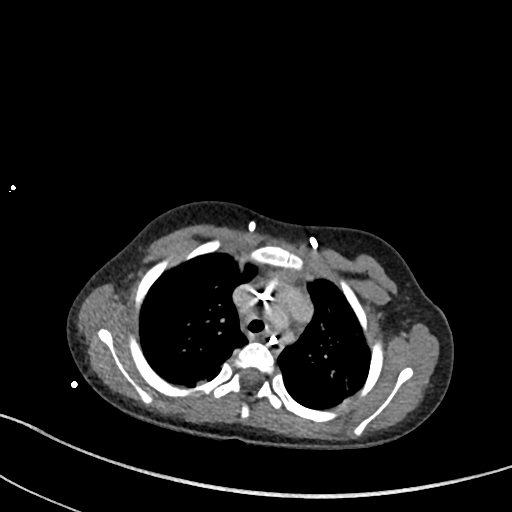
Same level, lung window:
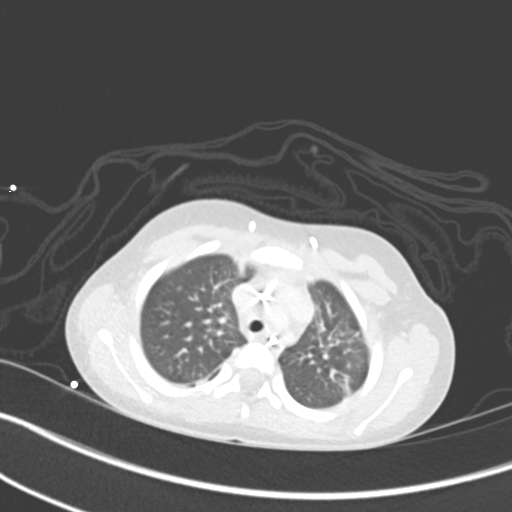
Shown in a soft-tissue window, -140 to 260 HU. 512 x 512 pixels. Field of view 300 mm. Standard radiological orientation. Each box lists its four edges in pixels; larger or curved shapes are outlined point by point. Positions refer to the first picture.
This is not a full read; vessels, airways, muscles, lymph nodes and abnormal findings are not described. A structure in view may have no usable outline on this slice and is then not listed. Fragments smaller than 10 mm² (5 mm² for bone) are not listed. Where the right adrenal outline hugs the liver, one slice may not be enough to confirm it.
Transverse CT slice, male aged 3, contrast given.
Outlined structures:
- Spinal canal: left=239, top=367, right=264, bottom=392
- Right lung: outline (207, 254) (226, 254) (241, 276) (248, 266) (255, 272) (249, 280) (238, 283) (231, 290) (239, 331) (246, 341) (235, 347) (217, 366) (218, 371) (213, 377) (206, 375) (190, 386) (169, 381) (150, 364) (140, 338) (140, 313) (150, 289) (163, 274)
- Left lung: outline (317, 280) (330, 282) (341, 293) (359, 325) (369, 354) (367, 374) (361, 386) (351, 391) (349, 377) (344, 373) (341, 386) (345, 394) (338, 403) (328, 407) (307, 407) (299, 403) (288, 392) (278, 362) (284, 349) (300, 338) (316, 315) (318, 307) (309, 286)
- Thymus: outline (263, 266) (276, 266) (291, 270) (299, 275) (299, 279) (296, 283) (292, 284) (276, 276) (264, 275) (260, 271)
- Esophagus: left=260, top=327, right=286, bottom=353
- Bones: outline (101, 330) (106, 330) (110, 334) (115, 355) (119, 363) (133, 382) (149, 396) (149, 401) (147, 402) (142, 398) (136, 388) (119, 368) (112, 355) (111, 349) (100, 338) (98, 334); outline (132, 341) (135, 342) (145, 361) (157, 376) (170, 386) (179, 390) (185, 390) (187, 392) (184, 395) (167, 395) (149, 384) (142, 376) (132, 356) (130, 348); outline (161, 263) (165, 264) (163, 270) (149, 286) (143, 296) (138, 300) (136, 298) (136, 295) (142, 279) (152, 268); left=190, top=242, right=218, bottom=256; outline (225, 365) (227, 365) (231, 370) (230, 376) (225, 381) (221, 382) (207, 392) (199, 389) (200, 386) (213, 380) (220, 373); left=214, top=376, right=239, bottom=396; left=237, top=343, right=273, bottom=371; left=242, top=408, right=247, bottom=416; left=253, top=247, right=301, bottom=267; left=258, top=383, right=280, bottom=407; outline (278, 375) (281, 377) (285, 390) (295, 402) (311, 410) (328, 412) (332, 414) (332, 417) (324, 421) (315, 421) (312, 419) (302, 417) (288, 409) (285, 406) (282, 398) (273, 388) (273, 380); outline (343, 285) (347, 286) (350, 289) (361, 307) (365, 315) (364, 325) (361, 323) (356, 312) (348, 300) (343, 290); outline (406, 368) (409, 368) (412, 371) (410, 377) (397, 388) (394, 394) (380, 410) (379, 413) (377, 413) (371, 418) (363, 429) (359, 433) (357, 433) (357, 427) (372, 414) (374, 414) (379, 409) (380, 406) (385, 403) (392, 390) (395, 388) (400, 373); outline (377, 345) (381, 351) (381, 368) (374, 384) (366, 393) (363, 393) (370, 370) (372, 352) (374, 347)
- Skin surface: outline (205, 200) (232, 202) (297, 224) (363, 230) (388, 243) (443, 313) (451, 331) (451, 376) (435, 409) (407, 434) (380, 445) (355, 449) (288, 449) (209, 439) (153, 425) (119, 411) (87, 384) (70, 351) (66, 330) (68, 314) (77, 295) (89, 279) (153, 219) (182, 204)